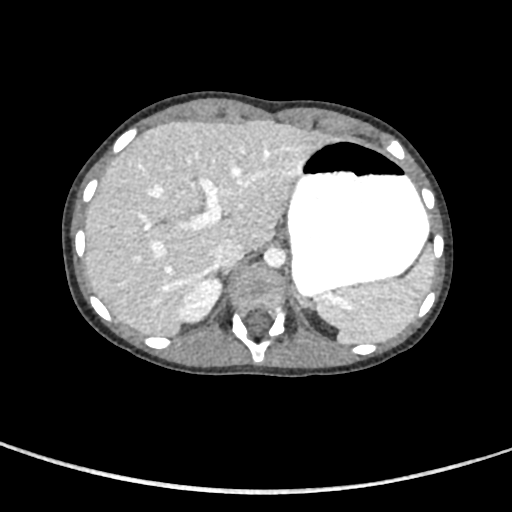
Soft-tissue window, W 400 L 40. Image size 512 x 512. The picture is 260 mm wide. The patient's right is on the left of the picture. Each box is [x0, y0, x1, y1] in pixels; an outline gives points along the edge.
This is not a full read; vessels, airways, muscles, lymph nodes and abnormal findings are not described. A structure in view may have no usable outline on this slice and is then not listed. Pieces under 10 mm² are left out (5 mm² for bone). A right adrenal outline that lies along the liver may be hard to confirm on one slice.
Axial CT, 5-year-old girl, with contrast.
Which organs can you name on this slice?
Spinal canal, liver, spleen, stomach, right adrenal gland, left adrenal gland and right kidney.
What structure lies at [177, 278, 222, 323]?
Right kidney.
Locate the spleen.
Outline 428,243 431,243 433,251 433,276 413,318 386,340 340,343 337,340 338,329 317,311 318,297 349,286 402,278 416,264.
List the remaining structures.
- Spinal canal: [243, 308, 271, 333]
- Liver: outline 251,121 274,122 336,137 319,143 299,161 285,208 267,242 247,249 240,240 228,238 217,245 214,252 217,266 188,288 177,303 175,316 180,327 175,333 152,334 128,325 100,299 86,271 86,217 105,172 133,141 158,126 178,122 232,125
- Stomach: outline 335,139 361,142 396,160 419,194 429,221 429,232 414,261 400,275 305,296 291,278 288,209 303,159 320,144
- Right adrenal gland: [209, 267, 228, 279]
- Left adrenal gland: outline 292,284 302,297 313,303 315,308 314,310 310,308 303,308 299,304 293,294 291,287
- Skeleton: [75, 231, 84, 255]; [83, 180, 97, 201]; [90, 297, 110, 320]; [114, 130, 135, 152]; [145, 337, 169, 348]; outline 236,314 238,315 245,327 246,337 250,341 256,345 259,345 265,341 269,342 263,352 263,358 260,361 254,360 248,346 232,330 233,318; [269, 308, 283, 335]; [353, 344, 375, 354]; [387, 141, 404, 159]; [419, 293, 434, 316]; [422, 189, 434, 208]; [433, 235, 443, 257]
- Outer skin contour: outline 205,91 232,92 269,100 316,100 348,106 385,122 413,146 434,176 445,201 453,247 447,295 434,322 416,343 381,363 346,373 298,377 206,375 177,371 146,361 115,345 89,324 72,297 64,266 62,217 70,188 89,157 132,115 165,98